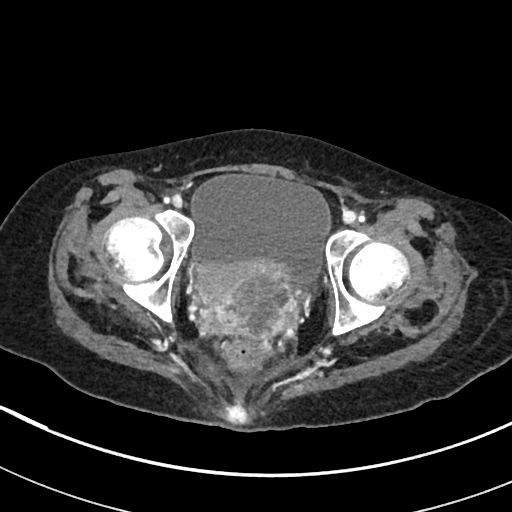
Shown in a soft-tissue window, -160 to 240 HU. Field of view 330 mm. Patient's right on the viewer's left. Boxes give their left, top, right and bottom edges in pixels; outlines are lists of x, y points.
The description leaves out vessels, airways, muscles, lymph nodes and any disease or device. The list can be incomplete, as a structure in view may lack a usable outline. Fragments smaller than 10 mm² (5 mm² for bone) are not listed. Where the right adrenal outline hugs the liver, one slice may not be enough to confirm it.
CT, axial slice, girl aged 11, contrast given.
Anatomy:
[{"structure": "right femoral head", "location": ["outline (129, 217) (146, 218) (157, 226) (162, 236) (159, 247) (163, 253) (163, 263) (156, 273) (141, 280) (132, 281) (122, 278) (118, 274) (104, 244) (108, 228) (115, 222)"]},
{"structure": "urinary bladder", "location": ["outline (225, 174) (256, 175) (307, 184) (323, 196) (329, 208) (330, 221) (323, 241) (321, 268) (313, 280) (306, 283) (294, 281) (285, 267) (271, 258) (229, 263) (197, 262) (192, 258) (197, 231) (191, 212) (192, 196) (207, 180)"]},
{"structure": "uterus and cervix", "location": ["outline (257, 261) (276, 262) (301, 291) (291, 324) (281, 333) (265, 339) (202, 332) (197, 325) (197, 308) (193, 300) (194, 266) (198, 263) (235, 265)"]},
{"structure": "rectum", "location": ["left=227, top=340, right=262, bottom=373"]},
{"structure": "left femoral head", "location": ["outline (372, 243) (384, 243) (393, 246) (404, 255) (409, 265) (410, 277) (406, 288) (393, 298) (382, 302) (365, 299) (354, 289) (350, 281) (350, 267) (354, 258) (364, 247)"]},
{"structure": "other bones", "location": ["outline (166, 210) (179, 213) (189, 219) (194, 226) (193, 235) (185, 249) (172, 282) (170, 321) (162, 319) (131, 298) (123, 288) (124, 284) (138, 285) (156, 282) (169, 269) (174, 254) (174, 243) (166, 229) (155, 217) (157, 213)", "left=230, top=408, right=244, bottom=421", "outline (344, 230) (363, 233) (368, 237) (368, 239) (348, 251) (343, 258) (341, 263) (341, 280) (345, 290) (360, 302) (372, 306) (383, 306) (384, 309) (375, 319) (343, 333) (334, 334) (336, 297) (328, 268) (326, 245) (333, 235)"]},
{"structure": "outer skin contour", "location": ["outline (245, 128) (317, 138) (445, 192) (485, 204) (510, 217) (510, 361) (449, 397) (403, 413) (329, 427) (239, 434) (97, 399) (71, 387) (46, 367) (1, 351) (0, 223) (38, 178) (72, 160)"]}]